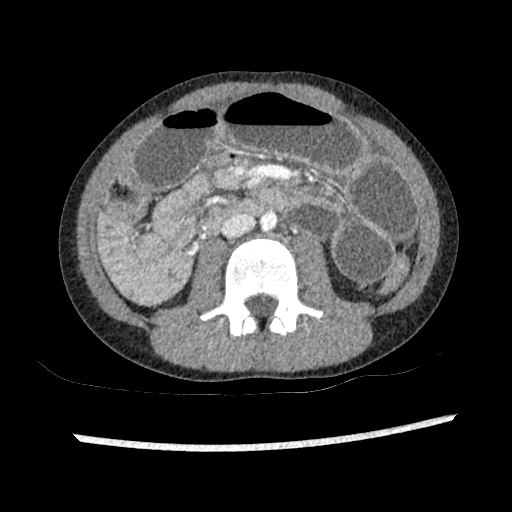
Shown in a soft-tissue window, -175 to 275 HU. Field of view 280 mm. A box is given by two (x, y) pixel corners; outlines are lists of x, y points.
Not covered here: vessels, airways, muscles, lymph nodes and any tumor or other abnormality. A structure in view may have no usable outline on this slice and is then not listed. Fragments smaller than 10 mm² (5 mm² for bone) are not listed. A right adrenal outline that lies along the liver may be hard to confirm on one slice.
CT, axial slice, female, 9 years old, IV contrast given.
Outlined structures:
Small intestine at outline (259, 90) (285, 93) (357, 125) (369, 145) (395, 161) (409, 179) (419, 203) (419, 220) (414, 234) (406, 240) (396, 240) (394, 261) (387, 271) (374, 283) (362, 285) (336, 267) (329, 243) (291, 225) (277, 211) (269, 210) (260, 215) (233, 211) (223, 219) (217, 233) (210, 235) (204, 230) (191, 243) (188, 254) (193, 260) (192, 270) (176, 294) (151, 306) (128, 300) (112, 284) (100, 261) (97, 216) (102, 209) (130, 226) (138, 235) (147, 233) (152, 227) (154, 210) (163, 193) (148, 192) (135, 181) (132, 155) (136, 145) (155, 122) (173, 111) (225, 105) (238, 96). The large intestine is at outline (127, 158) (129, 159) (130, 174) (133, 182) (143, 190) (148, 197) (147, 213) (144, 217) (132, 224) (125, 223) (114, 216) (104, 208) (103, 204) (110, 180) (121, 163); outline (399, 253) (404, 254) (410, 261) (410, 270) (407, 278) (403, 284) (394, 291) (383, 296) (379, 296) (376, 294) (376, 292) (388, 272) (394, 265) (396, 261) (396, 256). The bones are at outline (257, 238) (277, 241) (288, 250) (295, 265) (297, 299) (303, 305) (321, 311) (319, 318) (299, 313) (293, 331) (285, 335) (274, 332) (270, 324) (279, 301) (271, 294) (258, 292) (248, 296) (243, 303) (255, 322) (252, 332) (233, 335) (229, 318) (224, 313) (201, 319) (202, 315) (219, 307) (224, 301) (226, 269) (232, 253) (240, 245). Skin surface: outline (228, 71) (307, 72) (344, 82) (365, 92) (422, 144) (447, 182) (457, 216) (458, 239) (455, 262) (445, 292) (431, 316) (412, 337) (361, 369) (335, 377) (302, 380) (250, 378) (202, 382) (172, 377) (138, 365) (107, 346) (85, 324) (68, 295) (59, 259) (60, 221) (70, 187) (86, 159) (123, 119) (150, 98) (186, 80).